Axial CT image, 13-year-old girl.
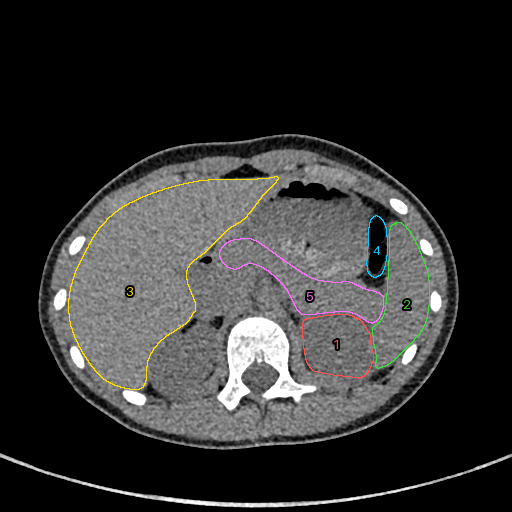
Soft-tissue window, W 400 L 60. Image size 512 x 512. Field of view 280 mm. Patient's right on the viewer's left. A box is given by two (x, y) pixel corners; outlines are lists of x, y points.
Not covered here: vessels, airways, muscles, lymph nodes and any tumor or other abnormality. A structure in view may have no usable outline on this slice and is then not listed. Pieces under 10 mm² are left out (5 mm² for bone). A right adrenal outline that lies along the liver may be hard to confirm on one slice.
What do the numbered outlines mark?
1: left kidney
2: spleen
3: liver
4: large intestine
5: pancreas
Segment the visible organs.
| Structure | Location |
|---|---|
| Liver | outline (274, 176) (278, 177) (276, 182) (247, 216) (229, 228) (187, 268) (186, 278) (195, 301) (195, 311) (185, 324) (153, 349) (147, 361) (143, 387) (129, 389) (103, 379) (78, 346) (68, 313) (69, 291) (75, 270) (98, 228) (122, 206) (164, 188) (198, 180) |
| Right kidney | outline (200, 322) (212, 325) (216, 332) (217, 352) (213, 369) (190, 389) (172, 398) (165, 398) (154, 389) (150, 380) (149, 367) (152, 358) (165, 341) |
| Duodenum | (188, 253)-(214, 319) |
| Pancreas | outline (240, 238) (258, 241) (312, 278) (332, 282) (349, 281) (379, 292) (383, 296) (383, 308) (379, 318) (371, 323) (348, 311) (301, 314) (284, 286) (267, 270) (252, 263) (233, 269) (221, 261) (221, 247) (230, 240) |
| Spinal canal | (241, 363)-(279, 390) |
| Stomach | outline (289, 175) (331, 181) (357, 200) (365, 228) (360, 273) (336, 279) (313, 275) (246, 232) (244, 225) (262, 199) |
| Left kidney | outline (330, 314) (352, 315) (360, 319) (369, 332) (373, 361) (364, 376) (358, 378) (317, 372) (307, 364) (303, 348) (302, 322) (306, 318) |
| Large intestine | (366, 215)-(387, 277) |
| Spleen | outline (396, 222) (401, 222) (410, 231) (427, 268) (429, 305) (420, 333) (393, 361) (377, 368) (372, 327) (380, 320) (385, 309) (389, 229) |
| Bones | (54, 289)-(66, 309); (69, 236)-(84, 254); (70, 346)-(84, 367); (123, 390)-(145, 405); outline (253, 317) (265, 318) (277, 324) (288, 343) (287, 370) (290, 377) (297, 384) (314, 386) (315, 389) (303, 393) (297, 401) (291, 395) (266, 398) (263, 395) (277, 381) (280, 374) (271, 364) (258, 359) (252, 361) (241, 374) (242, 383) (249, 392) (243, 395) (233, 408) (228, 409) (218, 399) (229, 378) (228, 338) (239, 322); (390, 198)-(407, 213); (402, 344)-(416, 363); (420, 239)-(432, 255); (430, 291)-(441, 311) |
| Skin surface | outline (279, 134) (321, 138) (361, 154) (409, 189) (433, 216) (447, 239) (457, 274) (457, 312) (440, 360) (421, 387) (392, 414) (370, 427) (334, 439) (243, 449) (203, 449) (157, 440) (128, 429) (78, 394) (60, 370) (46, 342) (39, 319) (38, 297) (50, 248) (72, 217) (105, 184) (151, 154) (184, 144) (227, 142) |